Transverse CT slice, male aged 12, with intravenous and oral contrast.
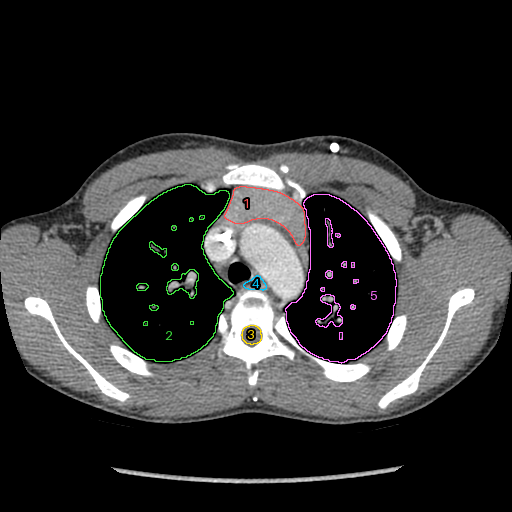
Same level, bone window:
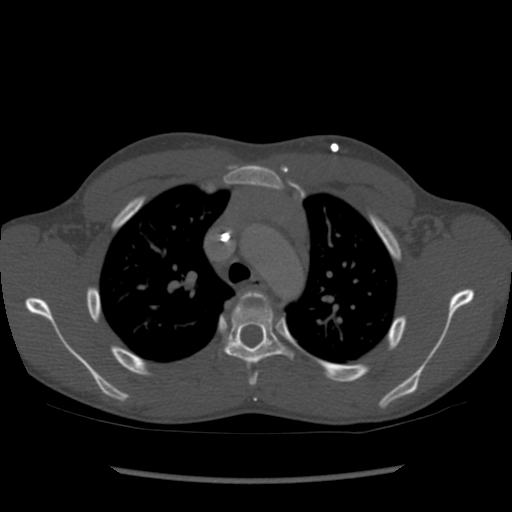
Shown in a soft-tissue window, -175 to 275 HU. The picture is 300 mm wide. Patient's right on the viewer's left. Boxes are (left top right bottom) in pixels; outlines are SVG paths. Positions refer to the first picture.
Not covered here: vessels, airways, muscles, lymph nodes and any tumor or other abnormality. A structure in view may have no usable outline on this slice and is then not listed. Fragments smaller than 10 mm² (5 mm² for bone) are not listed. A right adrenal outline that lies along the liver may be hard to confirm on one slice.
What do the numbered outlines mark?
1: thymus
2: right lung
3: spinal canal
4: esophagus
5: left lung
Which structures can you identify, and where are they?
Spinal canal: (241 325 261 344)
Right lung: outline M184 184L196 186L206 194L219 190L229 193L224 209L207 228L201 247L214 272L233 294L223 302L215 332L205 345L180 359L155 361L134 352L110 326L102 310L100 275L108 248L118 231L158 195Z with a hole M151 241L166 249L163 257L150 248Z with a hole M190 269L198 274L194 296L191 298L182 288L169 294L167 283L180 279Z
Left lung: outline M313 194H329L356 210L385 247L395 272V303L386 333L368 351L341 363L307 351L290 332L286 321L285 308L302 295L308 279L310 230L303 202Z with a hole M326 218L332 229L331 247L327 244Z with a hole M326 294L332 295L340 307L337 314L342 322L338 326L332 321L325 327L320 326L315 321L331 312V305L320 299Z
Thymus: outline M239 186L277 191L297 202L304 211L305 237L303 242L297 245L290 233L282 225L271 219L257 218L244 223H234L226 219L224 214L233 190Z
Esophagus: (243 275 266 290)
Skeleton: outline M32 297L40 298L47 303L57 329L64 340L104 379L120 391L124 392L127 395L125 399L119 400L105 394L100 389L88 369L65 347L52 323L41 315L31 313L26 308V299Z; (86 288 99 320); outline M139 197L143 198V202L140 207L120 226L114 228L112 226V222L116 216L129 202Z; outline M114 346H118L137 356L143 362L147 373H135L123 366L112 353V348Z; outline M239 303L249 308H257L266 304L273 313L272 322L274 324L281 318L284 320L293 341H289L275 329L273 331L278 340L292 352V357L276 354L247 365L242 359L229 355L225 351V335L220 328V318L223 317L225 319L227 324L226 330L229 331L232 312Z with a hole M252 323L260 328L262 339L258 344L250 347L241 340L240 334L246 325Z; (224 165 282 189); (242 292 264 299); (248 374 257 384); (321 361 367 381); outline M372 215L380 220L394 236L401 252L399 258H396L392 255L377 232L370 220V216Z; outline M465 288H469L473 291V298L469 303L462 305L454 312L439 346L423 368L416 389L411 393L392 400L384 407L380 406V400L393 388L408 378L425 361L444 331L448 318V305L451 297L459 290Z; (388 316 405 348)
Outer skin contour: outline M179 132L248 143H274L319 135L351 138L386 155L428 192L470 204L492 215L510 231L511 272L510 299L490 352L464 379L425 407L388 421L349 425L313 423L263 413H243L188 423L137 421L87 405L38 380L20 355L1 299V227L17 218L43 212L62 203L99 165L126 146L151 136Z